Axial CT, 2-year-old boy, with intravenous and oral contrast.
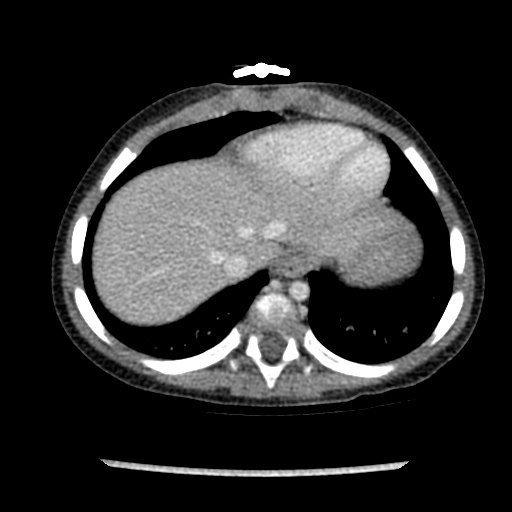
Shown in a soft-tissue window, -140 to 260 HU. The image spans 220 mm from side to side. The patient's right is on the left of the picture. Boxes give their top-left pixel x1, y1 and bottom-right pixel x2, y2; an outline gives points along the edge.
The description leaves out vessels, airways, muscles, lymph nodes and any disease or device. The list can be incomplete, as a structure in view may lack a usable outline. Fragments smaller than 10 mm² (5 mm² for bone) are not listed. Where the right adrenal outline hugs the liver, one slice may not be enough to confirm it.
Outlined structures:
Spinal canal: outline [272, 327, 280, 329, 285, 337, 285, 346, 283, 352, 280, 356, 275, 358, 264, 356, 261, 353, 258, 344, 260, 335, 266, 329]
Right lung: outline [95, 221, 88, 248, 88, 277, 92, 291, 101, 308, 114, 320, 130, 329, 156, 330, 182, 324, 228, 288, 247, 282, 261, 273, 265, 274, 266, 281, 255, 289, 246, 309, 221, 338, 211, 342, 209, 339, 212, 331, 208, 329, 205, 332, 205, 339, 199, 344, 201, 349, 196, 353, 178, 356, 173, 345, 166, 347, 159, 345, 148, 336, 131, 337, 125, 341, 106, 326, 90, 297, 85, 254, 90, 228]; outline [238, 112, 252, 114, 269, 112, 275, 115, 276, 119, 234, 135, 209, 153, 146, 167, 111, 190, 117, 178, 161, 136]
Left lung: outline [387, 142, 394, 144, 410, 164, 439, 210, 449, 243, 451, 288, 437, 322, 418, 344, 381, 361, 357, 361, 330, 349, 316, 336, 310, 323, 310, 278, 317, 273, 348, 291, 384, 297, 398, 292, 420, 276, 426, 260, 426, 241, 419, 224, 386, 191, 392, 173]
Heart: outline [303, 123, 353, 128, 376, 140, 389, 156, 387, 177, 375, 196, 355, 213, 326, 228, 310, 228, 295, 221, 250, 178, 240, 161, 240, 147, 250, 138]
Esophagus: outline [282, 257, 306, 258, 309, 261, 309, 267, 296, 277, 276, 273, 273, 269, 273, 262, 275, 259]
Liver: outline [223, 160, 237, 165, 260, 193, 304, 230, 319, 232, 336, 228, 376, 199, 386, 203, 405, 220, 395, 219, 373, 229, 340, 258, 283, 239, 256, 266, 220, 284, 164, 320, 133, 322, 115, 313, 100, 297, 94, 270, 98, 233, 113, 199, 131, 181, 148, 172, 182, 164]
Stomach: outline [398, 223, 411, 224, 418, 234, 420, 255, 417, 265, 402, 275, 372, 285, 357, 285, 348, 281, 342, 270, 342, 262, 347, 254, 364, 239, 386, 226]
Bones: x1=71 y1=216 x2=87 y2=263; outline [77, 288, 81, 289, 84, 292, 93, 311, 103, 327, 103, 334, 108, 340, 108, 342, 102, 339, 88, 325, 81, 314, 75, 298, 75, 291]; x1=100 y1=148 x2=135 y2=189; outline [233, 329, 236, 329, 239, 334, 239, 342, 237, 345, 232, 348, 224, 357, 205, 367, 180, 374, 167, 374, 158, 371, 143, 362, 143, 360, 173, 361, 197, 356, 219, 344, 230, 334]; x1=231 y1=362 x2=237 y2=369; outline [251, 336, 254, 336, 257, 339, 257, 346, 260, 353, 259, 360, 263, 364, 270, 367, 275, 367, 284, 363, 283, 355, 288, 345, 288, 340, 290, 338, 294, 340, 298, 356, 284, 363, 271, 387, 268, 386, 268, 383, 255, 360, 246, 353]; x1=257 y1=294 x2=288 y2=316; outline [308, 330, 322, 346, 340, 358, 366, 366, 392, 366, 393, 368, 387, 373, 376, 377, 361, 377, 336, 371, 324, 365, 304, 345, 304, 338]; x1=304 y1=366 x2=310 y2=375; outline [410, 147, 412, 147, 416, 151, 433, 176, 437, 187, 436, 192, 434, 192, 427, 185, 406, 155, 404, 151]; outline [457, 292, 460, 292, 463, 296, 460, 310, 453, 323, 445, 333, 438, 340, 432, 343, 438, 323, 451, 297]; outline [454, 228, 456, 228, 460, 232, 465, 249, 464, 266, 460, 273, 457, 272, 452, 263, 450, 237]
Skin surface: outline [258, 69, 299, 80, 342, 84, 378, 98, 403, 116, 420, 134, 457, 188, 481, 249, 483, 298, 475, 326, 460, 350, 419, 383, 331, 405, 295, 408, 215, 405, 132, 387, 95, 365, 64, 330, 52, 297, 53, 248, 66, 206, 96, 155, 126, 121, 160, 98]